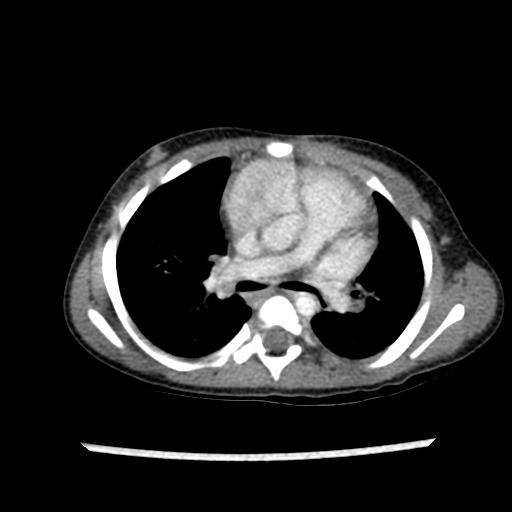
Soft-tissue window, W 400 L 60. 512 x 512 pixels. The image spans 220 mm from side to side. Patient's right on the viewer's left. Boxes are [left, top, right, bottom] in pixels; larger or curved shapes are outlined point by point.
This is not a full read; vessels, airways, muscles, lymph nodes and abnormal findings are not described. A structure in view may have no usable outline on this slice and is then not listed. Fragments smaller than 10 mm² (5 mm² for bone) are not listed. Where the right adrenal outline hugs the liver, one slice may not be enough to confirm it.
Transverse CT slice, girl under 2 years old, with intravenous and oral contrast.
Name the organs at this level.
Spinal canal, right lung, left lung, heart, esophagus, right breast and left breast.
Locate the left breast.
Outline 314,136 336,136 367,142 385,148 407,160 429,178 441,192 461,230 460,244 451,252 446,250 428,208 413,185 395,169 371,157 315,141 312,139.
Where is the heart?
Outline 262,158 321,164 343,174 369,196 378,216 379,238 375,253 360,272 348,278 300,276 259,267 238,254 228,233 224,189 238,167.
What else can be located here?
Spinal canal: [262, 327, 288, 355]
Right lung: outline 216,158 226,158 229,162 218,208 226,247 224,253 212,253 207,257 211,266 202,285 206,296 220,300 239,296 250,314 222,346 204,355 182,356 156,345 130,315 120,292 118,248 131,218 148,196 160,186
Left lung: outline 377,194 392,206 415,240 422,269 421,291 411,316 390,343 361,357 341,355 321,340 312,320 325,312 359,314 368,307 370,299 380,300 376,289 367,289 359,280 380,244
Esophagus: [255, 288, 292, 300]
Right breast: outline 216,128 243,129 264,134 205,142 188,147 168,157 145,173 131,188 111,216 98,247 90,249 86,246 84,238 98,209 116,180 132,163 166,140
Skeleton: outline 91,309 97,312 103,318 121,342 121,346 114,344 91,320 88,315 88,311; outline 114,236 116,238 116,280 125,319 129,327 146,346 157,354 177,362 197,365 199,367 189,370 177,370 163,364 144,350 124,327 105,287 103,274 101,272 101,256 103,249; outline 146,186 147,191 145,196 122,226 119,220 126,205 139,191; [160, 160, 191, 182]; outline 245,324 247,324 249,328 250,335 237,348 238,349 249,343 256,335 261,339 262,345 265,349 263,354 267,357 282,357 287,353 289,347 294,345 300,347 301,349 299,353 281,369 277,379 274,378 268,367 264,364 258,353 255,351 241,363 237,363 230,354 222,365 213,365 222,356 222,350 238,334; [259, 296, 301, 334]; [268, 143, 291, 157]; [367, 176, 391, 199]; outline 426,302 428,304 428,308 425,317 418,332 409,345 398,357 390,363 374,367 372,364 383,356 390,346 404,331 411,320 421,310; outline 457,304 461,304 464,307 464,313 462,317 447,326 419,354 413,358 411,357 410,355 435,332 447,317 452,308; outline 413,220 417,221 421,226 429,242 432,256 431,275 429,282 426,280 426,273 420,249 412,228
Outer skin contour: outline 216,126 300,135 351,136 376,142 412,160 441,189 465,232 501,283 505,307 493,334 464,359 398,385 321,399 281,396 253,401 222,401 190,397 125,375 91,355 68,326 64,315 64,288 74,255 96,209 116,179 143,152 179,134